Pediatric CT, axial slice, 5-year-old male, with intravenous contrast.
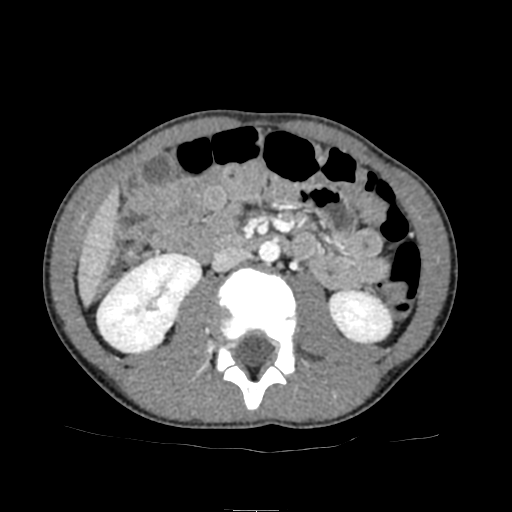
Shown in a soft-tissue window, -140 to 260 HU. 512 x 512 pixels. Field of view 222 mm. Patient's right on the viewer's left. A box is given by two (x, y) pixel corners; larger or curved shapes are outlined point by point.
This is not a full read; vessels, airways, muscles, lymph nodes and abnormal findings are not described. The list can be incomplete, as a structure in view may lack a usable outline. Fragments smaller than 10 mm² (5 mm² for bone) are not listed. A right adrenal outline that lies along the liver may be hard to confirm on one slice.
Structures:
| Organ or tissue | Where |
|---|---|
| Liver | outline (116, 185) (118, 186) (118, 204) (109, 251) (96, 291) (89, 304) (84, 307) (78, 284) (78, 267) (83, 243) (94, 215) (106, 196) |
| Large bowel | outline (133, 169) (138, 170) (143, 186) (130, 196) (130, 203) (134, 208) (151, 213) (154, 231) (137, 264) (94, 301) (114, 240) (121, 183); outline (250, 125) (264, 133) (285, 130) (342, 149) (359, 161) (355, 180) (352, 183) (334, 183) (316, 175) (306, 181) (292, 181) (274, 173) (261, 158) (253, 158) (244, 164) (219, 165) (196, 176) (179, 175) (176, 159) (168, 150) (171, 147) (199, 136); outline (368, 169) (379, 174) (393, 188) (399, 206) (409, 221) (408, 239) (419, 248) (419, 285) (415, 306) (402, 320) (395, 319) (373, 288) (387, 275) (395, 248) (385, 241) (378, 231) (379, 225) (386, 217) (388, 204) (380, 197) (362, 189) |
| Right kidney | outline (170, 253) (193, 258) (201, 267) (200, 279) (182, 300) (173, 324) (160, 344) (134, 353) (116, 349) (102, 337) (96, 324) (100, 304) (131, 270) (147, 260) |
| Small bowel | outline (253, 160) (260, 160) (273, 175) (295, 184) (321, 177) (330, 184) (350, 186) (356, 182) (360, 168) (365, 168) (361, 190) (385, 204) (384, 215) (376, 225) (376, 231) (383, 242) (380, 254) (389, 263) (385, 275) (371, 284) (371, 291) (329, 289) (306, 265) (286, 254) (292, 244) (291, 232) (296, 222) (281, 216) (284, 211) (297, 211) (307, 214) (316, 225) (315, 251) (318, 254) (350, 266) (356, 264) (352, 254) (331, 235) (326, 222) (316, 211) (286, 201) (264, 199) (249, 204) (237, 220) (237, 231) (222, 231) (210, 240) (210, 265) (201, 263) (184, 251) (167, 251) (161, 247) (155, 248) (151, 256) (142, 258) (154, 239) (156, 219) (151, 210) (132, 203) (135, 194) (146, 187) (164, 188) (180, 178) (197, 178) (221, 167) (244, 166) |
| Gallbladder | (140, 151)-(177, 186) |
| Duodenum | outline (227, 232) (234, 232) (246, 240) (253, 240) (258, 236) (266, 236) (271, 232) (274, 232) (286, 238) (289, 242) (289, 247) (285, 252) (282, 247) (281, 238) (278, 235) (274, 235) (271, 238) (263, 241) (254, 249) (242, 245) (227, 245) (215, 250) (213, 249) (212, 241) (214, 238) (220, 234) |
| Left kidney | outline (343, 291) (369, 293) (386, 307) (392, 318) (392, 326) (384, 338) (371, 343) (358, 343) (346, 337) (339, 330) (331, 315) (329, 301) (334, 294) |
| Bone | outline (242, 268) (278, 276) (291, 290) (295, 302) (295, 326) (291, 336) (294, 369) (288, 374) (281, 370) (286, 382) (269, 385) (254, 409) (246, 406) (241, 389) (225, 380) (224, 372) (217, 368) (219, 350) (224, 347) (247, 379) (258, 382) (278, 356) (279, 343) (262, 329) (248, 329) (234, 339) (228, 338) (222, 330) (232, 314) (220, 305) (219, 290) (234, 272) |
| Body surface (skin) | outline (209, 110) (307, 114) (337, 122) (419, 176) (433, 191) (447, 216) (457, 260) (456, 288) (447, 320) (431, 347) (387, 393) (345, 421) (309, 429) (277, 426) (191, 429) (158, 423) (133, 412) (103, 390) (70, 354) (52, 324) (43, 290) (44, 252) (53, 219) (72, 185) (98, 161) (152, 128) (180, 116) |